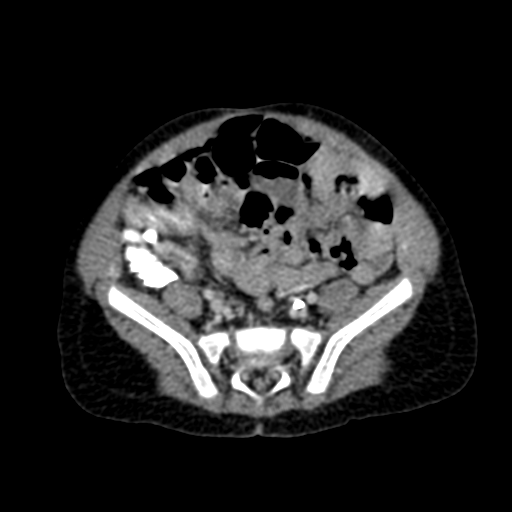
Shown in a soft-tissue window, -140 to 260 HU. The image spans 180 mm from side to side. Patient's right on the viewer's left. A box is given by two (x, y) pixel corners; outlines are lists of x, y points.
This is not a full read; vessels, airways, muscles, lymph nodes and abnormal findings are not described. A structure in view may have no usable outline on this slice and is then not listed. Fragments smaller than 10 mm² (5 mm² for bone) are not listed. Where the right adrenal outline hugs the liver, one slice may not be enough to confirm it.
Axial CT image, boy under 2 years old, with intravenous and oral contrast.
Outlined structures:
- Small intestine: outline (248, 113) (276, 116) (364, 161) (384, 178) (395, 204) (393, 259) (384, 273) (363, 285) (347, 275) (338, 275) (274, 288) (267, 294) (274, 302) (273, 307) (269, 311) (261, 311) (253, 297) (215, 270) (203, 238) (175, 235) (172, 238) (192, 252) (205, 270) (201, 280) (186, 281) (153, 251) (136, 227) (124, 224) (121, 213) (126, 196) (141, 193) (158, 183) (163, 176) (162, 163) (201, 141) (225, 119)
- Large intestine: outline (127, 227) (135, 229) (152, 252) (168, 268) (179, 276) (163, 287) (152, 287) (140, 280) (130, 269) (122, 246) (121, 233) (122, 230); (132, 165)-(161, 191); (275, 280)-(322, 298)
- Bones: outline (113, 286) (191, 343) (201, 365) (207, 372) (216, 390) (214, 395) (205, 397) (200, 394) (184, 360) (165, 339) (111, 305) (108, 293); (198, 333)-(229, 363); (232, 372)-(257, 397); (236, 327)-(285, 352); (273, 371)-(289, 391); (291, 328)-(320, 364); outline (404, 278) (411, 285) (411, 295) (365, 327) (343, 347) (335, 361) (330, 378) (323, 391) (319, 393) (308, 391) (307, 387) (330, 338) (340, 329) (365, 313)
- Skin surface: outline (277, 102) (314, 104) (358, 124) (395, 155) (434, 202) (455, 242) (475, 313) (477, 359) (471, 377) (457, 393) (436, 403) (402, 413) (358, 419) (296, 437) (204, 437) (146, 423) (114, 421) (88, 413) (74, 401) (64, 385) (56, 331) (64, 260) (76, 227) (91, 200) (128, 151) (168, 120) (201, 108) (255, 108)